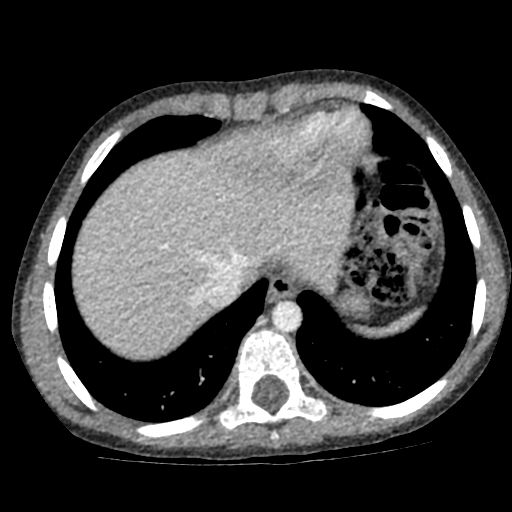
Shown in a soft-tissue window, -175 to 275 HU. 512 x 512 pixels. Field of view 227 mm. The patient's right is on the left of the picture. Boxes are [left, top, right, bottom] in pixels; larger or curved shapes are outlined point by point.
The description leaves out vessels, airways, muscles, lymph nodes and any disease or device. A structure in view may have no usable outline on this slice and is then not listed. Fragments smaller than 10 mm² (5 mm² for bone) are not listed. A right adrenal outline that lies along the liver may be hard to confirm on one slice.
CT, axial slice, 5 y, male, with intravenous contrast.
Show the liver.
Outline 281,121 296,127 307,149 332,143 346,147 353,154 350,165 352,208 332,290 324,291 287,265 271,265 255,273 234,299 166,354 134,359 108,346 85,320 73,287 76,243 98,199 126,171 145,160 167,152 196,148 233,130.
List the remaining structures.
Spinal canal: [251, 375, 289, 412]
Right lung: outline 163,116 202,116 217,121 218,127 193,143 162,149 134,161 120,171 88,207 75,233 69,257 71,297 83,326 107,353 118,360 137,365 154,364 177,352 255,284 264,280 267,286 263,307 239,340 229,372 217,392 192,413 152,421 131,417 108,407 83,383 64,348 55,289 68,223 90,179 115,146 141,126
Heart: outline 337,102 345,102 356,106 370,122 369,142 361,154 357,154 349,146 336,141 326,141 317,145 306,146 298,126 293,121 296,116 303,112
Esophagus: [268, 273, 295, 303]
Spleen: outline 421,305 425,306 423,312 408,327 397,333 382,337 371,337 357,333 349,328 349,326 352,324 367,327 386,326 404,314
Stomach: [335, 289, 370, 316]
Large intestine: outline 372,155 400,158 412,164 426,182 439,217 439,244 425,284 412,301 398,307 374,302 362,288 345,283 340,276 354,209 353,162 357,157
Bones: [43, 282, 56, 330]; [47, 217, 65, 264]; outline 59,357 65,361 72,369 87,391 95,409 87,406 67,384 57,362; outline 116,132 119,132 119,136 97,167 83,182 81,179 82,174 89,159 98,147 107,138; outline 190,417 201,421 196,426 185,432 166,436 153,437 144,435 138,431 138,429 143,426 172,422; outline 263,330 283,336 288,343 295,358 299,374 297,380 303,394 321,401 325,406 326,412 319,420 312,421 298,415 274,421 247,421 231,429 220,421 220,415 233,409 240,398 238,364 244,343 250,335 with a hole 266,373 278,376 289,390 288,400 275,416 271,416 250,399 254,383; [364, 91, 390, 108]; outline 441,380 445,380 446,383 437,394 427,403 407,415 385,419 378,416 374,417 371,413 375,408 393,406 404,402; [427, 137, 451, 175]; [463, 205, 480, 247]; [472, 279, 486, 334]
Skin surface: outline 311,69 360,72 404,91 446,133 489,199 510,241 510,303 480,374 456,402 425,425 398,437 356,448 218,461 133,455 83,439 62,421 39,390 20,353 12,326 14,289 24,249 44,200 64,163 101,117 139,93 179,82 245,80